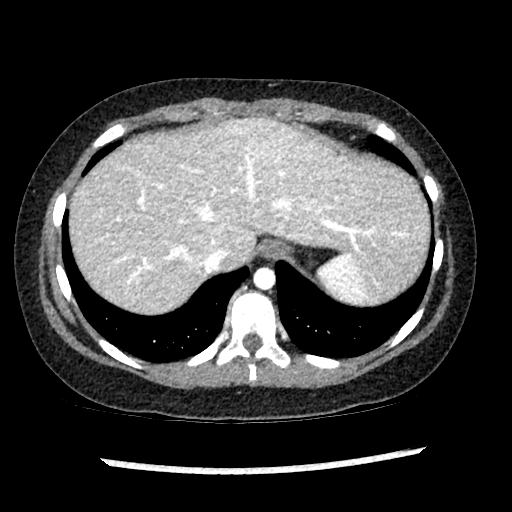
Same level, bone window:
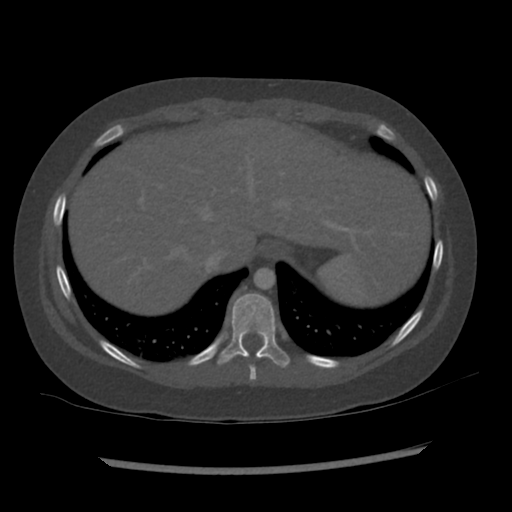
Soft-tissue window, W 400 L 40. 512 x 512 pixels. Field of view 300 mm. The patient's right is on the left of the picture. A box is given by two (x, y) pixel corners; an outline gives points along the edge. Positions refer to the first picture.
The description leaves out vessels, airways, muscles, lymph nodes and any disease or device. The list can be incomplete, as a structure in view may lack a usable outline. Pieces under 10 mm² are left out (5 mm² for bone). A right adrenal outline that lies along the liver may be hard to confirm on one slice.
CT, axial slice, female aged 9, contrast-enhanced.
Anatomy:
| Structure | Location |
|---|---|
| Right lung | outline (65, 231) (71, 257) (87, 287) (108, 304) (135, 316) (154, 318) (171, 314) (187, 304) (215, 276) (243, 268) (247, 275) (231, 292) (221, 326) (206, 347) (168, 361) (153, 361) (113, 343) (86, 318) (72, 289) (62, 256); outline (110, 146) (113, 146) (112, 149) (90, 165) (93, 158) (100, 151) |
| Liver | outline (239, 117) (281, 122) (334, 150) (395, 165) (411, 176) (425, 197) (429, 214) (429, 242) (417, 278) (393, 298) (371, 305) (364, 269) (352, 251) (307, 245) (259, 231) (255, 247) (243, 263) (210, 275) (184, 302) (171, 310) (138, 313) (112, 303) (97, 292) (76, 261) (69, 234) (70, 204) (81, 181) (106, 156) (129, 141) (154, 135) (186, 134) |
| Spinal canal | (242, 332)-(262, 351) |
| Esophagus | (260, 240)-(294, 258) |
| Left lung | outline (279, 262) (288, 264) (331, 301) (360, 310) (379, 308) (398, 299) (420, 279) (428, 263) (429, 276) (413, 312) (376, 347) (358, 355) (317, 355) (297, 345) (280, 318) (276, 278); outline (370, 137) (380, 138) (386, 144) (398, 150) (407, 159) (411, 166) (411, 170) (408, 170) (397, 161) (375, 151) (370, 144) |
| Stomach | (304, 259)-(317, 270) |
| Spleen | (317, 253)-(369, 305) |
| Skeleton | (52, 194)-(66, 226); outline (58, 265) (62, 268) (65, 273) (69, 284) (69, 299) (62, 293) (57, 280) (56, 267); outline (118, 124) (123, 128) (123, 132) (120, 135) (101, 145) (94, 145) (96, 140) (101, 135); outline (100, 340) (103, 340) (118, 349) (127, 357) (138, 364) (140, 367) (134, 367) (111, 356) (101, 346); outline (225, 332) (227, 336) (218, 344) (217, 349) (211, 358) (196, 365) (188, 364) (188, 362) (193, 357) (205, 350); outline (248, 293) (259, 294) (270, 302) (274, 313) (275, 342) (289, 358) (289, 362) (285, 367) (277, 365) (268, 357) (256, 357) (256, 352) (263, 345) (263, 339) (255, 330) (249, 331) (242, 338) (242, 345) (249, 354) (247, 357) (238, 354) (224, 363) (217, 363) (220, 353) (232, 340) (231, 308) (233, 303) (240, 296); (249, 364)-(256, 380); (306, 355)-(338, 368); (376, 124)-(394, 140); outline (420, 310) (422, 311) (422, 313) (418, 322) (401, 340) (396, 344) (392, 345) (394, 338) (401, 328) (414, 314); (424, 176)-(438, 200); (433, 240)-(443, 269) |
| Outer skin contour | outline (177, 78) (276, 78) (352, 84) (398, 103) (436, 140) (457, 172) (471, 209) (476, 244) (475, 277) (459, 333) (442, 361) (418, 385) (392, 399) (326, 417) (265, 423) (198, 422) (121, 411) (94, 403) (71, 389) (42, 359) (24, 320) (14, 272) (16, 224) (30, 179) (53, 142) (86, 110) (122, 90) |